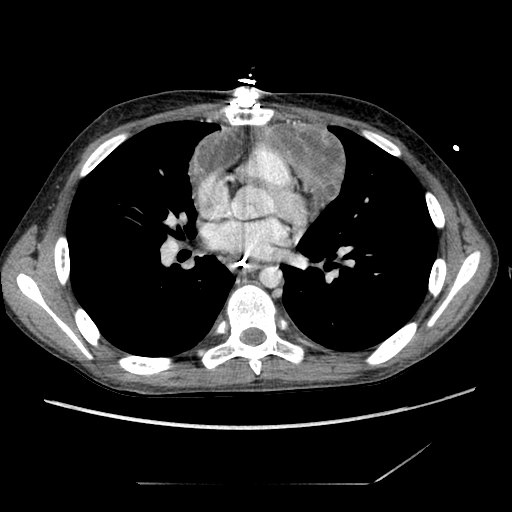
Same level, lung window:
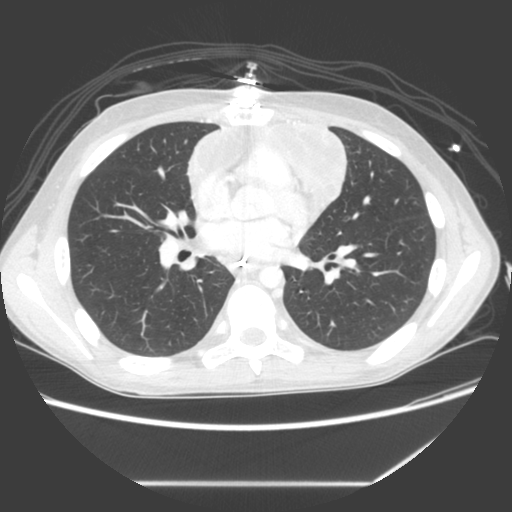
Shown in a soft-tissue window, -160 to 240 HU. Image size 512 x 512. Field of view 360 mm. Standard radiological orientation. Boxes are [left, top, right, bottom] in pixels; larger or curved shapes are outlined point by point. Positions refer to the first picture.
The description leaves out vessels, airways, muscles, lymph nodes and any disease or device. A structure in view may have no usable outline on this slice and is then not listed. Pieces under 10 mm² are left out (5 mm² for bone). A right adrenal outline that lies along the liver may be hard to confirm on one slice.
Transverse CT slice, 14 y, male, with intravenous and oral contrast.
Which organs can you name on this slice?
Spinal canal, right lung, left lung, heart, thymus and esophagus.
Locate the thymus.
Outline 282,123 321,126 342,145 343,176 337,194 329,202 316,207 286,156 267,142 254,143 218,171 200,176 190,173 189,165 197,146 214,132 226,127 265,127; about 31.8 cm² on this slice.
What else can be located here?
- Spinal canal: [241, 328, 263, 344]
- Right lung: outline 168,122 204,122 215,124 217,128 196,143 187,162 190,197 195,209 195,234 192,237 186,234 184,228 190,220 182,209 175,213 167,207 165,218 159,222 169,229 159,246 159,262 164,268 178,265 182,270 190,270 198,258 213,256 234,279 209,330 192,347 172,355 137,355 109,341 74,292 70,278 68,216 78,188 103,160 147,128 with a hole 129,205 139,208 145,215 129,208 with a hole 121,215 128,215 142,225 121,218; [178, 250, 190, 260]; about 124.1 cm² on this slice
- Left lung: outline 335,126 374,144 409,169 423,191 425,207 435,229 435,258 427,276 425,294 413,314 384,339 350,351 327,347 309,337 294,322 282,300 286,283 283,266 302,272 316,268 323,273 327,284 338,278 344,267 359,271 356,260 348,256 356,247 351,243 340,245 331,259 326,255 316,261 298,248 308,229 342,189 346,175 346,150 331,130; about 102.7 cm² on this slice
- Heart: outline 257,145 274,148 285,158 309,207 309,221 298,243 279,262 264,261 244,251 205,250 200,238 196,202 199,181 209,175 233,172; about 47.2 cm² on this slice
- Esophagus: [226, 254, 258, 276]; about 2.9 cm² on this slice
- Skeleton: outline 21,273 30,277 35,282 46,305 73,332 91,357 88,357 76,345 55,320 38,303 22,292 17,284 16,279; [54, 238, 69, 283]; outline 79,309 85,312 98,331 99,335 94,345 90,343 78,329 75,320 75,315; outline 121,135 123,135 124,138 92,169 82,175 82,169 88,158 107,140; [120, 356, 169, 374]; [198, 351, 201, 355]; outline 248,285 259,288 268,296 275,310 273,314 275,333 280,339 299,347 302,350 301,358 294,362 269,353 258,359 261,363 259,373 256,373 250,366 250,359 243,356 231,357 208,368 202,360 204,354 226,342 231,335 228,315 230,299 238,289 with a hole 249,327 258,327 263,330 267,336 266,340 257,346 242,343 239,336 244,329; [218, 322, 225, 332]; [224, 107, 273, 125]; outline 367,133 376,134 384,138 394,145 399,150 399,153 397,155 390,153 368,138 365,135; outline 412,323 415,324 414,334 410,340 397,353 385,361 377,364 373,364 368,361 368,359 387,339 405,326; outline 427,194 432,195 436,199 441,208 444,217 444,222 441,226 437,226 432,220 426,199; outline 476,252 478,252 479,258 474,273 453,295 435,321 431,325 428,325 433,315 447,298 454,285 454,282 456,280 462,264 471,254; [429, 259, 446, 295]
- Outer skin contour: outline 246,81 269,92 323,92 356,98 384,109 406,124 443,160 467,192 497,249 499,268 495,279 470,318 447,342 417,365 380,383 285,393 228,391 159,397 102,387 43,349 12,320 1,296 1,248 60,157 103,112 122,102 160,92 227,90